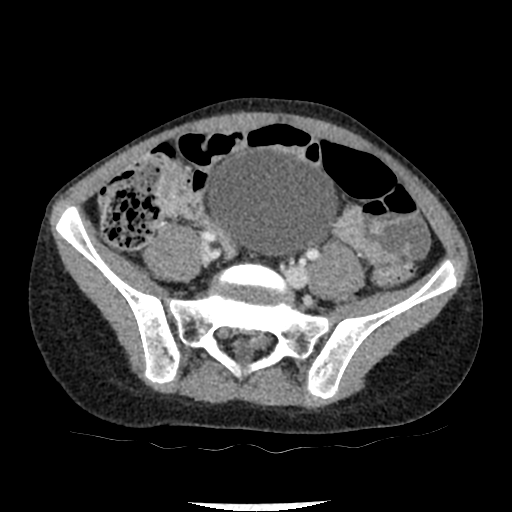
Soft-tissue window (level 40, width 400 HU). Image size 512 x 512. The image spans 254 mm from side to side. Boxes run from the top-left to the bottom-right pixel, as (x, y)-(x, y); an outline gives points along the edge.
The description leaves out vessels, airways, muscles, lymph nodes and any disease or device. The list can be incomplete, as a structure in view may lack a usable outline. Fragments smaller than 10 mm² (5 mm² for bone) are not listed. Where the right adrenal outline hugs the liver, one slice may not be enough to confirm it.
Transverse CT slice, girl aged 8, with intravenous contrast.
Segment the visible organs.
[{"structure": "large bowel", "location": ["outline (165, 140) (181, 159) (185, 188) (204, 201) (203, 217) (198, 222) (165, 217) (145, 246) (130, 251) (114, 250) (98, 235) (96, 193) (111, 178)", "outline (207, 214) (210, 215) (224, 233) (237, 245) (240, 250) (240, 253) (236, 257) (223, 262) (223, 252) (220, 243) (212, 232) (203, 224)", "outline (321, 137) (376, 154) (397, 174) (397, 184) (378, 198) (368, 200) (350, 198) (330, 179) (321, 165) (318, 141)", "(369, 260)-(417, 288)"]},
{"structure": "small bowel", "location": ["outline (276, 121) (301, 127) (316, 137) (319, 165) (288, 149) (274, 146) (252, 147) (235, 151) (217, 161) (205, 193) (194, 194) (186, 187) (183, 178) (188, 162) (175, 146) (175, 140) (181, 133) (249, 130)", "outline (399, 183) (406, 187) (417, 204) (430, 231) (431, 246) (422, 260) (405, 259) (370, 265) (332, 233) (332, 226) (344, 210) (346, 202) (382, 198)"]},
{"structure": "bladder", "location": ["outline (258, 148) (287, 151) (315, 166) (328, 178) (337, 197) (337, 212) (325, 234) (317, 242) (288, 255) (266, 255) (240, 245) (217, 222) (210, 209) (208, 191) (219, 166) (234, 154)"]},
{"structure": "bone", "location": ["outline (69, 207) (77, 210) (93, 248) (108, 268) (130, 287) (159, 300) (179, 353) (175, 374) (171, 380) (160, 383) (146, 376) (146, 358) (142, 340) (137, 321) (127, 300) (102, 271) (56, 229) (59, 219)", "outline (213, 295) (260, 306) (272, 307) (282, 303) (301, 314) (325, 318) (328, 328) (315, 339) (306, 357) (284, 355) (274, 363) (253, 370) (252, 364) (267, 358) (275, 350) (279, 341) (277, 336) (267, 330) (220, 326) (213, 331) (212, 337) (217, 348) (235, 363) (239, 370) (236, 374) (204, 347) (184, 343) (179, 335) (178, 321) (170, 309) (172, 300) (196, 301) with a hole (181, 306) (193, 314) (197, 311) (213, 324) (198, 342) (188, 342) (182, 337) (177, 313) with a hole (309, 321) (314, 321) (320, 327) (320, 331) (310, 340) (308, 351) (300, 356) (287, 345) (289, 341) (281, 332) (296, 324) (302, 329) (307, 329) (306, 323)", "(220, 264)-(284, 290)", "outline (446, 261) (449, 261) (454, 269) (456, 281) (453, 287) (396, 314) (372, 330) (356, 348) (341, 375) (337, 389) (330, 397) (323, 398) (310, 391) (309, 371) (341, 321) (376, 314) (406, 300) (426, 284)"]},
{"structure": "body surface (skin)", "location": ["outline (237, 98) (309, 101) (347, 114) (416, 167) (456, 213) (476, 261) (482, 303) (481, 333) (465, 377) (454, 392) (428, 414) (394, 427) (327, 435) (189, 427) (132, 429) (103, 421) (82, 409) (49, 372) (30, 324) (28, 284) (36, 240) (52, 197) (77, 173) (138, 136) (205, 106)"]}]